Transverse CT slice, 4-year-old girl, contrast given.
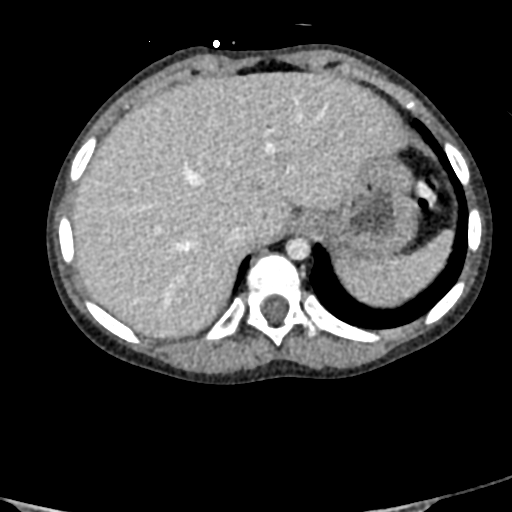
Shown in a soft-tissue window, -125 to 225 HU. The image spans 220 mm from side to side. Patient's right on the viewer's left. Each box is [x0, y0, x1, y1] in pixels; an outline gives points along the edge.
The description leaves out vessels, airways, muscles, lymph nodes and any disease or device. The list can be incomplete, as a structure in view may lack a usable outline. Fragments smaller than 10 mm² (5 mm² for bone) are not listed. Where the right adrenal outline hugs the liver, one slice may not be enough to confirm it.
Outlined structures:
- Spinal canal: outline 273,295 285,298 289,304 287,313 283,320 277,324 269,323 261,313 259,308 261,302 264,299
- Left lung: outline 318,252 321,254 328,276 333,281 333,284 337,290 346,300 356,307 357,312 355,315 360,318 365,318 368,316 371,318 378,318 382,316 388,321 389,323 387,325 381,327 371,327 361,323 351,323 345,319 341,319 327,306 316,292 311,279 316,265 316,255; outline 463,215 465,216 467,226 467,232 465,234 465,252 463,255 463,260 461,262 461,267 455,280 449,288 424,311 410,319 400,321 399,318 402,318 404,316 405,311 425,296 433,292 442,283 448,273 452,264 454,253 458,246 458,240 460,237 460,227 462,224
- Liver: outline 282,73 332,76 373,90 390,102 401,116 407,133 406,147 376,156 334,208 298,211 280,238 242,250 235,262 227,301 202,330 183,337 157,338 130,329 90,295 76,266 74,205 80,183 96,152 127,113 166,90 206,79
- Spleen: outline 447,229 452,229 454,236 443,265 424,287 401,303 391,306 364,303 346,289 338,276 334,262 336,252 369,261 392,260 418,250
- Stomach: outline 385,154 399,156 411,171 418,229 409,245 392,257 368,259 332,249 324,241 292,232 291,223 297,214 325,212 339,207 371,164
- Large intestine: outline 425,174 428,174 435,179 438,188 437,203 434,209 429,213 425,213 422,211 418,207 413,197 416,180
- Bones: [59, 219, 73, 261]; [71, 139, 94, 179]; outline 87,303 97,306 127,327 132,332 137,341 128,341 113,333 102,325 90,312; outline 237,298 242,300 244,303 244,307 235,329 231,333 219,338 209,339 207,336 208,334; outline 268,256 284,258 296,271 299,279 299,308 313,326 312,332 307,324 294,323 282,336 279,344 248,322 250,318 248,298 251,292 249,276 257,263 with a hole 274,292 283,295 290,304 288,314 284,320 285,325 276,329 267,326 259,311 261,300 269,293; outline 308,297 317,301 329,314 336,319 359,330 373,334 377,338 372,341 354,340 337,335 326,329 319,327 305,308 305,303; outline 460,283 463,285 463,287 461,293 454,303 439,318 427,323 426,321 431,310 456,285; [446, 144, 468, 183]; [468, 210, 481, 249]
- Skin surface: outline 296,44 345,46 390,66 435,105 463,141 483,181 491,214 489,261 475,300 446,333 428,345 349,377 281,377 216,385 172,377 111,355 91,341 72,320 56,290 48,263 48,208 68,151 94,113 125,82 149,64 173,52 192,46 241,51